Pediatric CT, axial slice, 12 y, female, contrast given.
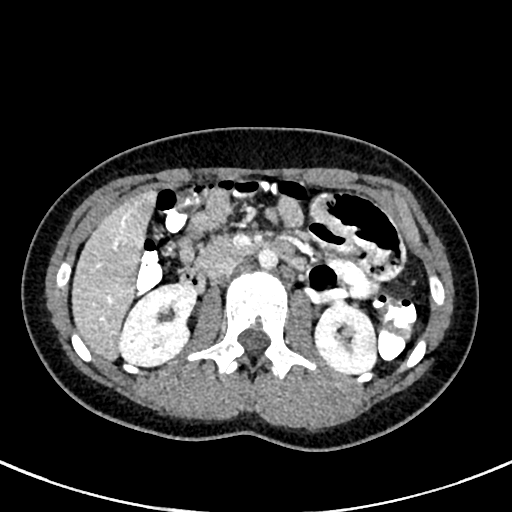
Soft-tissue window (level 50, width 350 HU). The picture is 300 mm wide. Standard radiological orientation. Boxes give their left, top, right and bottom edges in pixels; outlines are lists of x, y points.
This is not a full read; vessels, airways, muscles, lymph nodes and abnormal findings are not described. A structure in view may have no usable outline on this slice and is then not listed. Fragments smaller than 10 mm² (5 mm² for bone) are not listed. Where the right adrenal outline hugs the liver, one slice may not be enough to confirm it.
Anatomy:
[{"structure": "liver", "location": ["outline (150, 191) (154, 191) (153, 203) (141, 239) (133, 298) (119, 328) (117, 357) (109, 361) (84, 342) (76, 327) (71, 301) (76, 266) (97, 226) (125, 201)"]},
{"structure": "right kidney", "location": ["outline (174, 283) (188, 284) (195, 290) (195, 302) (185, 323) (189, 333) (187, 342) (177, 354) (161, 364) (139, 366) (129, 363) (119, 351) (120, 335) (129, 313) (147, 294)"]},
{"structure": "large intestine", "location": ["left=135, top=236, right=163, bottom=299", "outline (226, 179) (298, 180) (306, 185) (309, 194) (305, 201) (265, 191) (259, 191) (249, 197) (236, 198) (225, 189) (214, 188) (207, 193) (204, 201) (190, 214) (177, 234) (171, 235) (166, 231) (164, 228) (166, 215) (159, 214) (155, 209) (156, 194) (160, 189)", "left=371, top=292, right=417, bottom=360"]},
{"structure": "small intestine", "location": ["outline (214, 190) (225, 191) (235, 202) (235, 208) (229, 220) (221, 227) (207, 232) (199, 239) (189, 263) (185, 264) (177, 259) (164, 257) (160, 252) (160, 247) (182, 232) (188, 220) (194, 213) (203, 208) (208, 195)", "outline (336, 190) (366, 196) (386, 211) (400, 232) (406, 261) (402, 270) (383, 282) (367, 300) (346, 298) (317, 305) (304, 291) (307, 269) (317, 247) (275, 227) (265, 218) (264, 210) (275, 204) (279, 196) (295, 200) (301, 206) (304, 219) (300, 228) (305, 230) (310, 222) (310, 200)"]},
{"structure": "duodenum", "location": ["outline (216, 237) (226, 238) (235, 248) (242, 248) (261, 241) (288, 241) (294, 246) (297, 253) (305, 257) (305, 270) (303, 272) (296, 271) (269, 249) (260, 249) (249, 255) (237, 254) (225, 256) (215, 261) (207, 270) (205, 289) (203, 293) (199, 294) (191, 283) (181, 281) (178, 275) (191, 265) (202, 246)"]},
{"structure": "left kidney", "location": ["outline (339, 303) (348, 303) (357, 307) (372, 325) (376, 360) (367, 371) (342, 373) (327, 364) (318, 353) (315, 343) (318, 321) (327, 308)"]},
{"structure": "bones", "location": ["left=57, top=263, right=70, bottom=286", "left=72, top=335, right=90, bottom=360", "left=124, top=364, right=137, bottom=372", "outline (258, 272) (270, 274) (283, 286) (287, 307) (283, 342) (290, 351) (314, 364) (314, 369) (293, 364) (282, 378) (275, 374) (273, 363) (265, 354) (271, 339) (263, 329) (259, 314) (237, 336) (243, 352) (232, 360) (236, 363) (233, 371) (220, 372) (216, 361) (210, 357) (188, 359) (189, 355) (206, 350) (224, 338) (227, 331) (227, 294) (231, 283) (242, 275)", "left=358, top=372, right=371, bottom=381", "left=407, top=341, right=425, bottom=366", "left=430, top=278, right=444, bottom=304"]},
{"structure": "skin surface", "location": ["outline (233, 126) (324, 130) (374, 144) (414, 169) (459, 224) (469, 245) (477, 276) (479, 304) (473, 340) (464, 362) (447, 387) (425, 409) (398, 428) (364, 443) (334, 451) (291, 449) (248, 435) (204, 441) (169, 439) (125, 427) (88, 410) (56, 382) (38, 356) (22, 312) (22, 273) (36, 229) (58, 197) (92, 168) (129, 148) (175, 134)"]}]